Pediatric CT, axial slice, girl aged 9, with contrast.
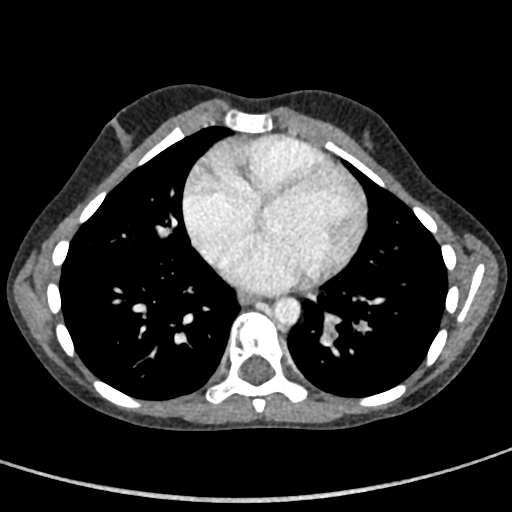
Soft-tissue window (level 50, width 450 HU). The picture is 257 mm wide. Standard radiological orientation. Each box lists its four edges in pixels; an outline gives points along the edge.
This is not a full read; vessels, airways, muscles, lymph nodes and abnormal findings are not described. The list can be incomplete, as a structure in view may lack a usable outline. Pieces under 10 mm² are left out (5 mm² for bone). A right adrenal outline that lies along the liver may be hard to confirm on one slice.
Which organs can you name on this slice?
Vertebral canal, right lung, left lung, heart, esophagus, right nipple area and left nipple area.
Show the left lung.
Outline (349, 167) (396, 198) (419, 221) (439, 247) (447, 281) (437, 330) (421, 360) (394, 385) (368, 395) (341, 395) (319, 387) (303, 373) (288, 344) (292, 332) (306, 321) (306, 302) (320, 305) (319, 298) (326, 298) (328, 291) (360, 261) (372, 235) (366, 190) with a hole (339, 286) (349, 293) (362, 292) (369, 297) (377, 293) (392, 296) (384, 305) (369, 308) (340, 296) (335, 290) with a hole (320, 306) (344, 319) (337, 342) (342, 352) (340, 361) (317, 343) (316, 335) (307, 332) (308, 324) (316, 329) (321, 326) with a hole (352, 317) (368, 319) (374, 331) (364, 338) (358, 334) (350, 335) (348, 320).
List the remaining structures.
- Vertebral canal: left=239, top=356, right=273, bottom=383
- Right lung: outline (207, 128) (223, 131) (193, 160) (185, 176) (181, 188) (181, 221) (189, 246) (231, 290) (238, 309) (229, 324) (221, 356) (202, 385) (172, 397) (137, 397) (107, 383) (80, 356) (62, 308) (62, 268) (70, 243) (115, 188) (160, 153) with a hole (168, 206) (180, 223) (173, 236) (160, 240) (151, 232) (153, 225) (162, 223) (167, 216) with a hole (122, 231) (128, 234) (127, 240) (107, 242) with a hole (189, 279) (196, 294) (186, 294) (182, 301) (181, 291) with a hole (113, 285) (121, 287) (129, 296) (120, 306) (109, 305) (109, 301) (117, 296) (111, 290) with a hole (136, 301) (148, 304) (150, 322) (140, 342) (135, 336) (141, 321) (129, 310) with a hole (187, 311) (194, 313) (194, 320) (185, 329) (196, 349) (194, 351) (184, 344) (175, 346) (171, 340) (173, 332) (165, 326) (180, 320) with a hole (156, 342) (160, 345) (156, 359) (146, 360) (133, 370) (131, 365) (148, 353)
- Heart: outline (259, 134) (284, 134) (317, 148) (348, 172) (363, 192) (366, 217) (357, 246) (339, 270) (304, 291) (265, 296) (241, 289) (204, 260) (188, 235) (183, 197) (192, 168) (217, 143)
- Esophagus: left=236, top=289, right=263, bottom=305
- Right nipple area: outline (113, 117) (135, 137) (136, 145) (132, 151) (127, 155) (124, 155) (121, 152) (117, 140) (108, 126) (108, 122)
- Left nipple area: left=358, top=124, right=376, bottom=155
- Bone: left=47, top=284, right=60, bottom=312; left=52, top=241, right=68, bottom=265; left=56, top=324, right=73, bottom=355; left=79, top=192, right=105, bottom=221; outline (97, 381) (102, 382) (117, 390) (139, 405) (137, 407) (126, 407) (110, 401) (96, 389) (94, 383); outline (177, 127) (183, 134) (182, 138) (170, 144) (145, 162) (141, 164) (139, 163) (140, 160) (152, 148); outline (251, 313) (266, 317) (273, 323) (282, 352) (279, 359) (281, 372) (289, 382) (305, 390) (306, 396) (302, 400) (294, 402) (279, 391) (248, 396) (232, 393) (217, 403) (207, 399) (208, 389) (221, 384) (229, 375) (232, 364) (229, 349) (234, 323) (241, 315) with a hole (253, 353) (264, 357) (276, 372) (270, 380) (259, 386) (253, 386) (237, 375) (240, 364); left=226, top=111, right=271, bottom=133; left=252, top=399, right=265, bottom=412; outline (329, 141) (338, 148) (354, 157) (371, 170) (383, 182) (383, 185) (378, 184) (348, 160) (328, 149) (325, 145); outline (401, 385) (405, 388) (403, 393) (391, 401) (375, 406) (366, 406) (361, 404) (361, 401) (365, 398) (380, 394); left=414, top=207, right=436, bottom=232; left=427, top=330, right=446, bottom=364; left=442, top=245, right=456, bottom=269; left=446, top=287, right=458, bottom=312; outline (480, 264) (482, 264) (484, 268) (481, 281) (474, 294) (465, 317) (461, 321) (459, 321) (458, 316) (468, 298) (474, 272)
- Body surface (skin): outline (179, 84) (210, 86) (252, 97) (321, 90) (354, 100) (378, 114) (431, 181) (486, 228) (507, 261) (509, 283) (478, 347) (444, 388) (407, 412) (356, 427) (181, 431) (145, 427) (102, 413) (73, 396) (48, 372) (18, 328) (6, 297) (8, 274) (20, 244) (105, 125) (138, 98)